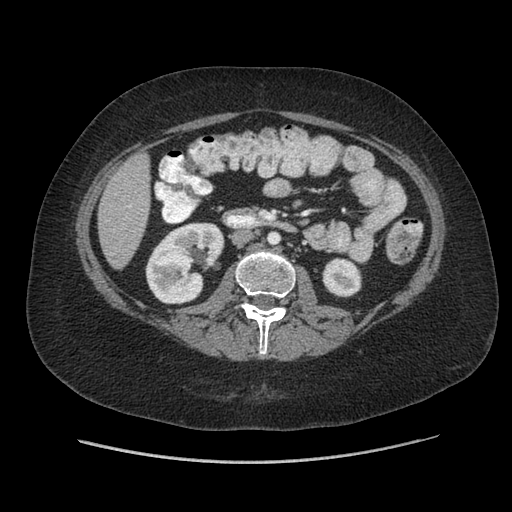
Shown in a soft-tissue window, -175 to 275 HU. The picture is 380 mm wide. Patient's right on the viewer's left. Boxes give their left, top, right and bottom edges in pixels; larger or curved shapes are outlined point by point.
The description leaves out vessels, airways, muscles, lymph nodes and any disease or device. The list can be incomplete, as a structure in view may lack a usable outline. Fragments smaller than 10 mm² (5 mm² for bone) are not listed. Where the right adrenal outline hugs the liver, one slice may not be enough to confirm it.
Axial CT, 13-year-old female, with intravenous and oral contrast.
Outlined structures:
- Liver: outline (137, 152) (147, 152) (150, 161) (149, 212) (143, 235) (132, 258) (124, 268) (117, 270) (106, 259) (99, 242) (99, 202) (115, 171) (130, 155)
- Right kidney: outline (192, 223) (214, 225) (222, 234) (223, 245) (211, 267) (201, 275) (202, 285) (195, 297) (183, 302) (164, 302) (154, 294) (148, 284) (146, 277) (148, 261) (154, 249) (166, 236) (175, 229)
- Large bowel: outline (285, 123) (297, 124) (310, 137) (323, 134) (345, 146) (353, 145) (370, 152) (374, 155) (374, 165) (365, 171) (352, 172) (340, 162) (328, 174) (311, 175) (306, 170) (300, 177) (287, 177) (278, 171) (269, 178) (263, 178) (256, 170) (246, 173) (241, 167) (216, 171) (205, 177) (212, 184) (211, 192) (184, 221) (168, 223) (162, 218) (164, 204) (155, 197) (154, 184) (159, 178) (158, 166) (167, 149) (177, 147) (183, 150) (202, 134) (218, 135) (230, 131) (239, 134) (244, 130) (257, 133) (264, 127) (276, 131); left=385, top=216, right=423, bottom=264
- Duodenum: outline (240, 208) (251, 209) (261, 218) (266, 220) (274, 220) (290, 224) (294, 226) (297, 229) (297, 231) (291, 231) (274, 226) (259, 226) (247, 228) (228, 227) (222, 220) (223, 214) (229, 210)
- Small bowel: left=263, top=178, right=291, bottom=198; outline (373, 169) (379, 170) (383, 176) (391, 177) (401, 185) (406, 204) (396, 217) (374, 232) (373, 250) (369, 260) (362, 263) (345, 253) (314, 249) (303, 234) (305, 227) (316, 222) (326, 223) (331, 219) (339, 219) (352, 229) (362, 220) (369, 208) (362, 205) (353, 193) (350, 179) (354, 175) (366, 174)
- Left kidney: left=322, top=258, right=362, bottom=298
- Bone: left=236, top=252, right=294, bottom=297; outline (245, 303) (253, 305) (258, 309) (264, 311) (276, 307) (283, 308) (285, 310) (283, 316) (280, 319) (274, 320) (269, 324) (267, 331) (267, 344) (264, 353) (261, 353) (258, 348) (260, 344) (260, 328) (255, 319) (246, 316) (246, 312) (242, 307) (242, 305)
- Body surface (skin): outline (208, 66) (299, 66) (350, 74) (392, 92) (433, 129) (460, 165) (475, 193) (495, 271) (498, 294) (495, 332) (485, 357) (471, 374) (403, 409) (343, 427) (304, 431) (202, 431) (135, 417) (93, 403) (73, 391) (46, 367) (30, 337) (26, 297) (38, 215) (56, 171) (89, 123) (117, 97) (154, 78)